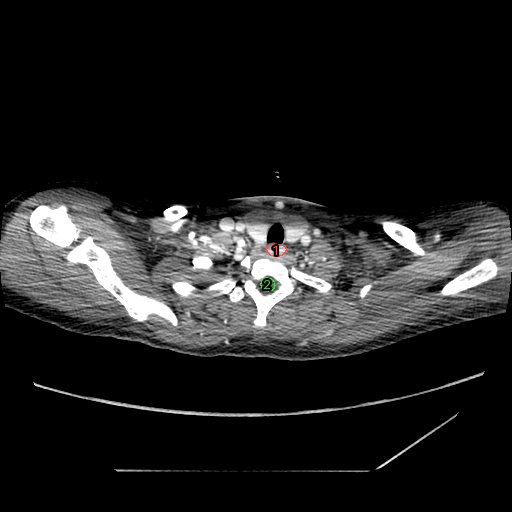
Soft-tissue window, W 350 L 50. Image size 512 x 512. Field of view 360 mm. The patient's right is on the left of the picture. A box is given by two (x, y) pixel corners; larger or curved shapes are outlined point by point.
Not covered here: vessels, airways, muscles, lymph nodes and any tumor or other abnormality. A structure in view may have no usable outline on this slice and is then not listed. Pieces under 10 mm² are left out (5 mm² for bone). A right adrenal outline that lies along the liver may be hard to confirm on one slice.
Pediatric CT, axial slice, girl, 15 years old, IV contrast given.
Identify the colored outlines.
1: esophagus
2: spinal canal
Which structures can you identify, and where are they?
Spinal canal: (260, 277)-(275, 291)
Esophagus: (266, 244)-(286, 256)
Skeleton: (30, 205)-(79, 247); outline (88, 237) (105, 251) (115, 274) (128, 289) (168, 307) (175, 316) (176, 324) (174, 325) (170, 320) (157, 313) (149, 313) (143, 320) (132, 317) (125, 306) (98, 282) (87, 264) (70, 261) (67, 258) (68, 254); (164, 205)-(186, 221); (173, 282)-(193, 296); (193, 255)-(211, 268); outline (227, 279) (234, 282) (234, 287) (240, 288) (243, 293) (243, 296) (236, 301) (232, 301) (230, 298) (230, 294) (234, 290) (233, 288) (226, 293) (223, 293) (220, 289) (210, 289) (210, 287) (214, 284); (241, 257)-(250, 267); outline (260, 259) (267, 259) (271, 262) (279, 262) (284, 266) (287, 270) (287, 276) (292, 280) (291, 283) (293, 288) (289, 294) (276, 302) (270, 308) (265, 317) (265, 324) (262, 326) (256, 325) (254, 323) (254, 320) (257, 317) (257, 306) (253, 298) (245, 290) (244, 285) (249, 280) (255, 285) (255, 288) (262, 296) (268, 296) (278, 290) (281, 284) (269, 274) (258, 279) (252, 275) (252, 266) (257, 260); outline (292, 268) (309, 276) (323, 280) (330, 285) (330, 288) (327, 291) (323, 292) (316, 287) (295, 278) (291, 274); (360, 285)-(370, 296); outline (385, 222) (396, 223) (410, 229) (414, 234) (415, 242) (423, 251) (423, 254) (417, 254) (393, 239) (384, 230); outline (488, 259) (490, 259) (497, 268) (495, 275) (492, 278) (486, 281) (482, 281) (453, 294) (444, 294) (442, 292) (444, 287) (452, 280)
Outer skin contour: outline (67, 180) (118, 184) (199, 200) (287, 196) (342, 210) (422, 208) (476, 200) (494, 202) (510, 217) (510, 295) (502, 310) (494, 315) (428, 331) (364, 353) (307, 361) (191, 355) (137, 341) (69, 331) (12, 308) (1, 294) (0, 272) (1, 217) (7, 205) (31, 188)